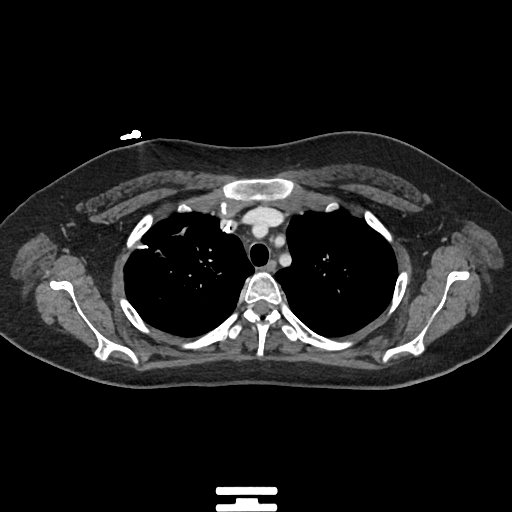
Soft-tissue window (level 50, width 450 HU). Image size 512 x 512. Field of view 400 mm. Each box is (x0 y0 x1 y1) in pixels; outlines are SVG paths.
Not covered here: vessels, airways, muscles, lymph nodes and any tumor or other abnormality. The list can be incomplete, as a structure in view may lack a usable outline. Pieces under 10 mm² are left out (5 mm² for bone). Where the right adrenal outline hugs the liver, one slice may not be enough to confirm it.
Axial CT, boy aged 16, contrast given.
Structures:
Vertebral canal: (254 300 268 314)
Right lung: outline M191 212L213 216L222 232L236 236L253 271L244 279L233 310L218 325L204 333L185 336L155 327L140 316L126 295L124 267L133 252L148 247L142 238L153 226L176 214Z with a hole M185 225L189 227L182 236L172 235Z with a hole M158 247L165 256L164 258H160L157 253L153 252Z; area 69.2 cm²
Left lung: outline M337 210L362 220L385 240L393 251L397 276L389 302L374 319L344 335H322L292 310L276 273L292 264L286 236L290 221L307 212L328 214Z with a hole M326 253L330 256L327 262L322 259Z; area 68.9 cm²
Esophagus: (264 260 276 271)
Bone: outline M51 281H68L72 285L75 301L85 318L107 340L128 348L134 354L137 362H135L125 352L118 349L112 350L105 359L98 357L95 354L98 348V338L95 333L78 312L76 304L69 292L65 289H53L50 287L49 284Z; outline M123 299L137 313L147 329L146 332L137 328L128 319L120 303Z; outline M148 215L151 217L152 220L150 226L130 246H128V239L133 230Z; (179 204 191 211); outline M234 314L236 315V317L227 329L229 331L235 326H239L240 329L234 337L226 335L220 340L214 341L207 345L197 348L184 346L186 344L195 342L202 338L216 329Z; (222 204 225 212); (224 178 292 200); (244 309 259 321); (245 272 281 303); outline M258 324L268 325L265 333V339L263 342V350L260 355L258 354Z; (266 309 279 323); outline M283 305H285L307 328L314 333L328 340L339 343H348L349 345L341 349L330 350L315 346L303 341L298 337L294 340L290 339L282 329L283 326H289L292 328L293 327L282 311Z; (329 204 337 210); outline M367 212H369L384 227L388 232L391 238L390 239H388L366 221L365 214Z; outline M453 271H466L469 275L466 279L454 280L449 285L445 293V299L442 306L434 314L433 319L425 330L422 338L423 349L417 354L410 351H399L392 354L386 360H384V356L388 350L402 346L412 341L424 329L428 318L434 313L442 300L445 292L447 277Z; outline M402 273H405L407 276L405 289L399 303L392 311H390L393 304L396 283L399 276Z
Body surface (skin): outline M331 132H371L400 140L448 166L510 208L511 329L488 351L438 377L392 389H335L259 383L137 389L81 377L51 365L1 337L0 222L45 186L109 150L138 142L174 138L219 147H264Z